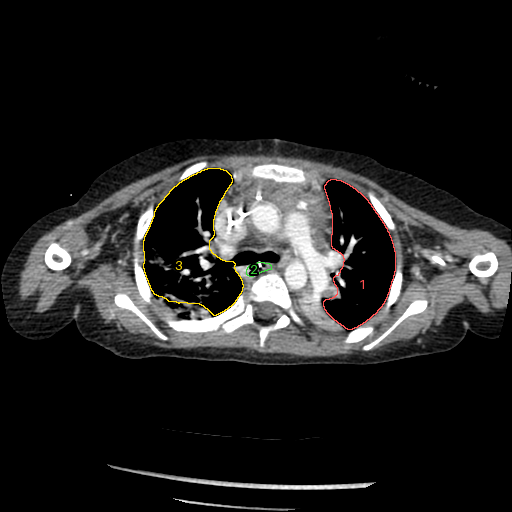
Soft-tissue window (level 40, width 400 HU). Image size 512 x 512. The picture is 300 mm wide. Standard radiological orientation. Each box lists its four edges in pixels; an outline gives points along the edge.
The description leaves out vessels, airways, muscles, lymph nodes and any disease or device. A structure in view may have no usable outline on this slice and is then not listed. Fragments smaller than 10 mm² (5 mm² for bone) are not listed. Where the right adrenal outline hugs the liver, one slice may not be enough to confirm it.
CT, axial slice, 6 y, female, IV and oral contrast given.
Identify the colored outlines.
1: left lung
2: esophagus
3: right lung
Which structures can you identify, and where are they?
Spinal canal at outline (264, 301) (270, 301) (275, 305) (275, 313) (271, 317) (262, 318) (257, 314) (256, 305) (259, 302). The right lung is at outline (207, 168) (226, 170) (232, 178) (215, 212) (214, 235) (209, 241) (209, 248) (221, 259) (235, 263) (243, 284) (235, 302) (216, 315) (198, 303) (168, 301) (154, 294) (143, 268) (143, 240) (156, 207) (179, 182). Left lung at outline (330, 179) (349, 184) (368, 200) (387, 228) (395, 251) (395, 271) (384, 303) (369, 319) (352, 329) (334, 320) (323, 306) (325, 299) (337, 293) (333, 277) (340, 271) (344, 260) (331, 246) (332, 214) (324, 189). Esophagus at left=246, top=262, right=271, bottom=276. Bones at outline (53, 243) (57, 244) (65, 250) (70, 257) (69, 264) (60, 270) (52, 269) (45, 262) (45, 253) (50, 245); outline (118, 294) (125, 294) (154, 327) (166, 338) (161, 338) (133, 311) (118, 306) (114, 300) (114, 298); outline (136, 263) (141, 268) (149, 288) (149, 301) (146, 301) (139, 292) (135, 277); left=137, top=209, right=152, bottom=239; outline (241, 296) (243, 300) (243, 310) (236, 315) (226, 319) (216, 329) (202, 332) (178, 331) (169, 324) (169, 322) (171, 321) (177, 322) (183, 320) (202, 320) (206, 318) (213, 318) (232, 307); left=181, top=163, right=205, bottom=178; outline (248, 305) (250, 305) (252, 308) (253, 321) (251, 323) (244, 323) (235, 329) (227, 332) (224, 329) (223, 325) (242, 315) (245, 312) (246, 307); outline (268, 274) (276, 274) (285, 284) (290, 301) (290, 305) (288, 307) (282, 307) (267, 299) (258, 301) (252, 297) (256, 295) (252, 290) (252, 286) (254, 283) (262, 276); outline (273, 164) (294, 167) (302, 173) (302, 178) (299, 181) (277, 182) (267, 177) (257, 177) (254, 174) (254, 170) (257, 167) (270, 166); outline (283, 315) (285, 315) (289, 319) (289, 322) (283, 327) (270, 329) (267, 332) (261, 344) (260, 331) (263, 328) (273, 328) (277, 321); left=346, top=327, right=372, bottom=342; outline (416, 300) (426, 301) (427, 304) (423, 311) (409, 315) (404, 318) (376, 344) (369, 349) (364, 349) (364, 346) (375, 341) (386, 332) (402, 316) (409, 306); outline (371, 195) (383, 206) (388, 213) (393, 224) (392, 228) (390, 228) (386, 224) (374, 207) (370, 199); left=388, top=272, right=401, bottom=305; outline (489, 252) (493, 253) (496, 257) (498, 263) (497, 268) (489, 276) (477, 276) (471, 271) (469, 268) (469, 264) (475, 256) (483, 255). Skin surface at outline (184, 138) (225, 141) (277, 138) (312, 147) (355, 152) (412, 174) (506, 226) (510, 229) (511, 240) (510, 302) (499, 328) (486, 337) (466, 337) (444, 351) (364, 365) (345, 362) (257, 365) (233, 360) (206, 361) (163, 356) (136, 359) (113, 353) (71, 327) (42, 339) (32, 339) (19, 333) (10, 322) (1, 300) (1, 264) (20, 237) (43, 216) (79, 198) (115, 164) (153, 146).